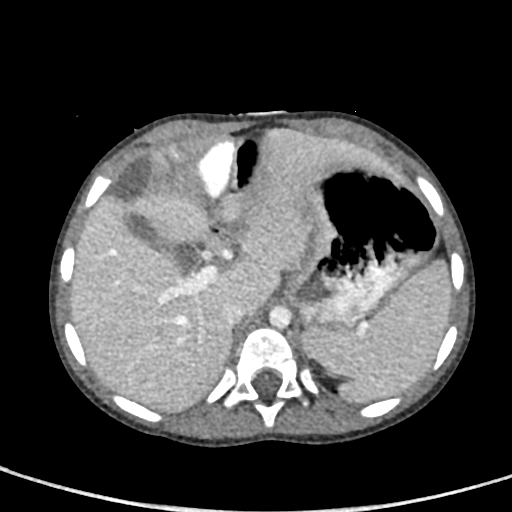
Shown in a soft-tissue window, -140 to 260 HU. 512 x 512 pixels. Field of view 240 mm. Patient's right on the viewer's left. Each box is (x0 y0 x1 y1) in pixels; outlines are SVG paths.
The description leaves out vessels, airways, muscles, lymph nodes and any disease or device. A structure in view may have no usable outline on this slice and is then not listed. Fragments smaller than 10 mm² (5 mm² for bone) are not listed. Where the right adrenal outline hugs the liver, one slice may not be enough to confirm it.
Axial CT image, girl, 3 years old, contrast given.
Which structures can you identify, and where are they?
Spinal canal: outline M260 368L274 369L281 374L279 386L274 396L268 400H265L260 396L251 380L252 374Z
Liver: outline M276 128L354 144L382 159L402 180L359 164L333 165L311 180L307 200L315 226L303 257L297 265L281 273L278 287L255 310L249 311L243 303L233 299L223 303L232 330L231 346L221 376L200 401L186 409L170 412L142 405L114 391L90 367L72 320L78 244L96 204L104 194L128 203L155 191L178 193L197 202L206 211L208 233L230 242V248H212L199 241H164L151 220L136 209H127L123 213V225L143 247L177 265L179 288L183 294H199L240 258L246 213L262 147L267 132Z
Gallbladder: outline M143 156L147 157L151 164V176L146 189L141 194L131 200H123L112 195V188L114 182L121 170L133 159Z; outline M128 211H136L142 214L156 230L159 239L164 243L190 242L203 244L204 247L200 252L203 264L200 270L187 278H182L180 275V267L175 260L150 249L128 230L124 222L125 213Z
Spleen: outline M434 260L444 264L451 293L447 323L430 369L418 382L397 395L366 402L345 399L339 387L352 378L309 356L302 348L303 330L313 327L345 336L362 335L375 314L389 303L396 291L414 273Z
Stomach: outline M243 135L256 136L260 141V152L245 207L243 225L241 229L236 230L217 218L213 213V209L216 201L226 191L231 172L234 146L237 139Z; outline M340 166L376 170L406 184L424 201L439 231L435 254L395 289L385 305L354 328L342 327L311 315L292 305L285 295L286 271L302 262L317 227L309 200L310 186L323 171Z
Duodenum: (209 221 227 237)
Small intestine: outline M216 136H232L234 139L227 182L213 201L211 209L180 191L148 190L154 175V163L149 155L151 149L171 142Z
Bones: (60 248 74 281); (65 324 85 364); (85 176 110 206); outline M115 396H120L128 399L157 414L160 418L156 421H151L134 415L121 408L116 403L114 399Z; (208 369 235 402); outline M259 329L274 330L285 339L291 351V358L295 362V381L300 393L297 396L279 397L277 393L283 381L282 374L274 367L264 365L254 372L250 380L257 397L252 400L240 399L227 406L225 401L238 382L237 366L243 345L249 334Z; (256 402 283 426); (301 370 317 393); (361 398 399 417); (418 178 443 215); (434 327 456 369); (451 253 463 288)
Skin surface: outline M268 110H329L358 116L396 136L431 169L455 209L471 254L475 313L467 346L447 382L426 405L406 419L356 441L337 445H302L265 440L223 449H204L133 429L105 413L78 388L54 342L48 311V284L54 249L66 215L96 163L135 130L176 114L211 112L232 115Z